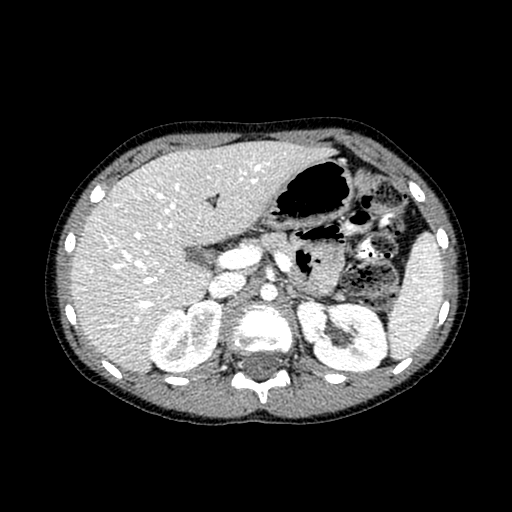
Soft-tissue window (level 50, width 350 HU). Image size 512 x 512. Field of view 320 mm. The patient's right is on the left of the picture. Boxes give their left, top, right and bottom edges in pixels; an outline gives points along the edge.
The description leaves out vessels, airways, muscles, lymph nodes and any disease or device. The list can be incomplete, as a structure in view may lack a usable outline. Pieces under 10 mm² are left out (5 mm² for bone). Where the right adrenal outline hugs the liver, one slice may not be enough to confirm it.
Transverse CT slice, 11-year-old boy, IV and oral contrast given.
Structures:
Spinal canal: outline (266, 355) (272, 355) (274, 357) (277, 364) (275, 372) (271, 376) (264, 379) (255, 378) (249, 375) (245, 370) (244, 366) (246, 361) (253, 356). Liver at outline (256, 141) (329, 148) (337, 153) (312, 160) (287, 177) (276, 188) (258, 218) (244, 231) (186, 247) (187, 261) (212, 272) (203, 296) (198, 301) (174, 307) (159, 318) (148, 341) (147, 354) (151, 366) (147, 372) (130, 371) (116, 364) (88, 339) (72, 298) (74, 259) (90, 215) (119, 180) (167, 154). Gallbladder at outline (190, 248) (214, 250) (215, 255) (212, 267) (210, 268) (195, 261) (189, 260) (186, 256) (186, 251). Spleen at outline (424, 230) (431, 232) (438, 248) (442, 278) (440, 302) (433, 322) (419, 345) (405, 357) (394, 360) (390, 355) (390, 320) (402, 287) (412, 246). Stomach at outline (327, 159) (341, 164) (351, 178) (353, 196) (348, 207) (334, 219) (319, 225) (300, 228) (273, 228) (266, 225) (263, 219) (264, 212) (283, 184) (301, 169). The pancreas is at outline (280, 231) (286, 232) (286, 239) (293, 251) (296, 266) (317, 289) (319, 297) (314, 297) (292, 284) (288, 277) (288, 272) (292, 265) (292, 261) (284, 250) (278, 248) (272, 254) (269, 254) (264, 249) (261, 243) (262, 236) (266, 233). The small intestine is at outline (354, 210) (362, 210) (371, 214) (375, 218) (375, 223) (372, 229) (347, 237) (345, 266) (335, 291) (327, 296) (298, 267) (295, 251) (288, 235) (293, 230) (304, 230) (333, 223). The large intestine is at outline (358, 168) (387, 176) (408, 193) (408, 204) (402, 215) (406, 229) (397, 237) (399, 247) (391, 261) (398, 274) (398, 283) (389, 296) (375, 300) (348, 295) (340, 285) (348, 265) (348, 240) (374, 230) (377, 224) (377, 217) (363, 209) (356, 198) (354, 172). Right kidney: outline (205, 301) (215, 301) (221, 306) (213, 351) (203, 362) (190, 369) (184, 371) (161, 369) (153, 361) (150, 353) (151, 340) (156, 327) (172, 310) (179, 309) (186, 315) (191, 306). Left kidney at outline (307, 301) (325, 305) (358, 304) (374, 312) (386, 339) (386, 352) (379, 363) (372, 369) (349, 371) (336, 369) (319, 360) (304, 336) (297, 315) (298, 305). Bones at left=65, top=234, right=75, bottom=251; left=66, top=306, right=75, bottom=322; left=91, top=186, right=103, bottom=201; left=103, top=361, right=120, bottom=377; left=167, top=376, right=187, bottom=385; outline (280, 371) (284, 371) (287, 374) (289, 380) (284, 385) (271, 387) (267, 391) (267, 396) (265, 401) (263, 402) (261, 401) (257, 392) (253, 389) (236, 387) (232, 383) (233, 378) (238, 373) (241, 373) (246, 378) (260, 384) (273, 378); outline (255, 306) (272, 308) (285, 320) (291, 333) (291, 342) (287, 349) (277, 348) (242, 351) (237, 347) (235, 339) (236, 327); left=326, top=374, right=344, bottom=383; left=394, top=358, right=410, bottom=373; left=410, top=183, right=423, bottom=201; left=436, top=229, right=447, bottom=247; left=439, top=302, right=448, bottom=322. The skin surface is at outline (315, 116) (349, 118) (375, 128) (431, 177) (451, 205) (465, 241) (469, 294) (457, 335) (440, 362) (413, 386) (375, 407) (342, 419) (304, 425) (198, 425) (175, 421) (134, 407) (87, 379) (60, 345) (44, 294) (44, 275) (52, 234) (64, 206) (78, 185) (118, 146) (154, 126) (188, 120) (269, 122).